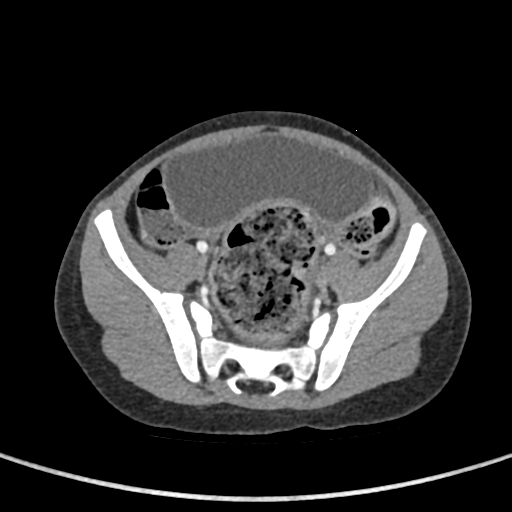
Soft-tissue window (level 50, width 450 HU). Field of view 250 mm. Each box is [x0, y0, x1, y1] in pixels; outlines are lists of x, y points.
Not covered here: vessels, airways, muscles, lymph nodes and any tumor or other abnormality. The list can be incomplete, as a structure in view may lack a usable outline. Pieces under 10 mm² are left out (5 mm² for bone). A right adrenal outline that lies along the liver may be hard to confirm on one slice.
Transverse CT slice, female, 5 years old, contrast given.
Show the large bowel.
Outline 152,166 157,166 161,172 165,192 176,218 191,229 205,233 218,233 219,237 216,241 194,237 166,249 155,248 142,241 136,213 135,193 140,180; outline 379,198 390,200 396,208 396,218 392,230 377,245 374,254 370,257 361,258 347,252 339,245 336,238 336,230 356,217.
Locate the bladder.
Outline 262,133 289,134 358,160 373,180 370,200 359,212 339,224 326,223 302,205 290,201 256,206 216,231 203,231 184,223 175,213 168,196 164,181 166,161 180,152.
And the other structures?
Rectum: outline 274,203 290,204 306,211 317,226 319,241 307,307 299,327 280,343 260,345 238,336 219,313 210,293 209,268 226,231 255,208
Bone: outline 107,209 111,212 121,245 139,274 160,293 179,293 183,297 182,307 195,340 199,375 197,381 188,379 182,372 165,324 153,302 110,257 94,222 95,218; outline 193,301 206,309 211,316 212,338 219,342 265,351 300,349 307,346 310,328 315,319 327,313 330,317 328,330 321,345 314,350 313,369 309,376 302,380 303,385 299,388 289,387 271,395 276,388 273,381 239,377 234,382 240,391 236,393 227,381 244,374 245,370 236,359 229,357 223,360 217,374 212,377 204,366 201,352 203,339 190,309 with a hole 281,362 289,363 294,371 295,377 291,384 269,374; outline 415,223 419,223 426,232 409,273 373,309 362,324 336,379 325,389 317,389 315,386 321,352 334,330 338,318 338,307 343,303 358,302 369,297 387,279
Body surface (skin): outline 255,110 316,116 363,140 422,196 451,242 469,284 469,331 457,366 446,385 430,402 413,413 376,425 297,430 267,436 199,435 159,429 134,421 114,408 91,384 67,349 55,317 56,280 70,238 91,200 126,168 178,132 217,116